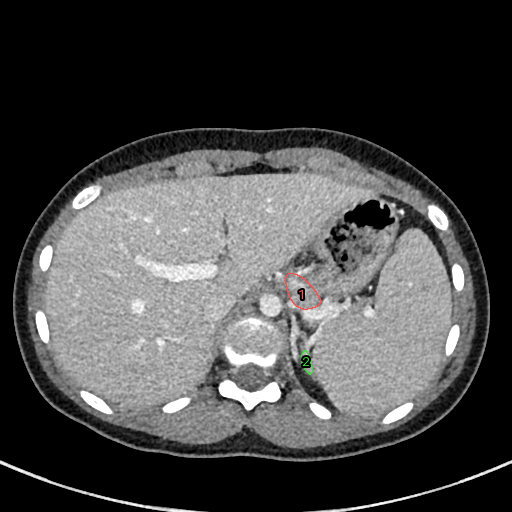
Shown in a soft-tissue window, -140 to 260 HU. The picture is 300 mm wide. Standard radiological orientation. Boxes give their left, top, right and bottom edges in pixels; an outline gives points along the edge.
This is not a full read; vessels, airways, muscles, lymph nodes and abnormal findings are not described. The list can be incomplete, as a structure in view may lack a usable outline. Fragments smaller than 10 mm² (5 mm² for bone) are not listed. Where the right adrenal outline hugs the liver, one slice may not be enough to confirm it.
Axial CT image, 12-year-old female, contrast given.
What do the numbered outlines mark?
1: pancreas
2: left kidney
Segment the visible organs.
[{"structure": "spinal canal", "location": ["left=236, top=364, right=264, bottom=390"]},
{"structure": "liver", "location": ["outline (295, 172) (320, 176) (353, 188) (372, 189) (378, 196) (357, 199) (336, 212) (293, 251) (282, 270) (259, 279) (223, 315) (216, 328) (209, 365) (191, 390) (158, 405) (122, 410) (97, 393) (75, 385) (66, 376) (52, 350) (45, 308) (46, 288) (56, 244) (80, 211) (106, 192) (129, 186) (178, 179)"]},
{"structure": "spleen", "location": ["outline (410, 228) (417, 228) (428, 237) (444, 266) (450, 285) (450, 327) (437, 368) (426, 388) (418, 396) (380, 417) (365, 418) (334, 404) (318, 378) (312, 352) (323, 324) (337, 317) (351, 303) (374, 294) (380, 272) (397, 239)"]},
{"structure": "stomach", "location": ["outline (369, 199) (387, 202) (399, 218) (398, 230) (385, 260) (355, 295) (321, 295) (309, 275) (323, 267) (324, 263) (313, 252) (309, 241) (341, 210)"]},
{"structure": "pancreas", "location": ["left=285, top=273, right=321, bottom=309"]},
{"structure": "left adrenal gland", "location": ["outline (289, 312) (292, 312) (295, 315) (298, 326) (302, 331) (303, 330) (306, 333) (309, 343) (309, 353) (302, 339) (299, 336) (295, 339) (298, 361) (294, 360) (290, 346) (289, 336) (291, 331) (291, 319) (288, 314)"]},
{"structure": "left kidney", "location": ["left=301, top=350, right=312, bottom=374"]},
{"structure": "bones", "location": ["left=36, top=312, right=49, bottom=341", "left=40, top=246, right=51, bottom=269", "outline (92, 186) (95, 186) (99, 189) (99, 192) (96, 197) (83, 207) (74, 207) (73, 201) (77, 195) (83, 190)", "outline (83, 391) (93, 394) (101, 399) (107, 405) (110, 412) (105, 413) (87, 403) (81, 395)", "left=164, top=398, right=189, bottom=412", "outline (226, 380) (234, 383) (240, 389) (248, 392) (255, 392) (261, 390) (268, 384) (273, 382) (277, 385) (279, 389) (279, 396) (274, 401) (262, 400) (250, 409) (247, 409) (239, 400) (227, 397) (220, 392) (219, 387)", "outline (227, 346) (229, 346) (236, 353) (241, 355) (257, 354) (262, 357) (265, 357) (273, 354) (275, 356) (275, 359) (270, 365) (267, 366) (262, 366) (253, 362) (237, 365) (231, 362) (228, 358) (225, 351) (225, 348)", "left=241, top=318, right=262, bottom=329", "left=310, top=403, right=329, bottom=419", "outline (406, 403) (410, 403) (411, 408) (404, 416) (389, 423) (386, 423) (384, 421) (385, 417) (391, 411)", "left=428, top=206, right=447, bottom=229", "left=446, top=326, right=459, bottom=354", "left=452, top=265, right=463, bottom=289"]},
{"structure": "skin surface", "location": ["outline (294, 127) (336, 130) (391, 151) (437, 185) (467, 222) (487, 277) (489, 327) (477, 371) (455, 406) (436, 423) (409, 439) (361, 455) (327, 461) (282, 461) (246, 456) (181, 457) (141, 451) (107, 439) (55, 409) (39, 392) (26, 369) (16, 338) (12, 310) (14, 279) (22, 248) (34, 223) (52, 198) (94, 160) (146, 136) (188, 128) (264, 130)"]}]